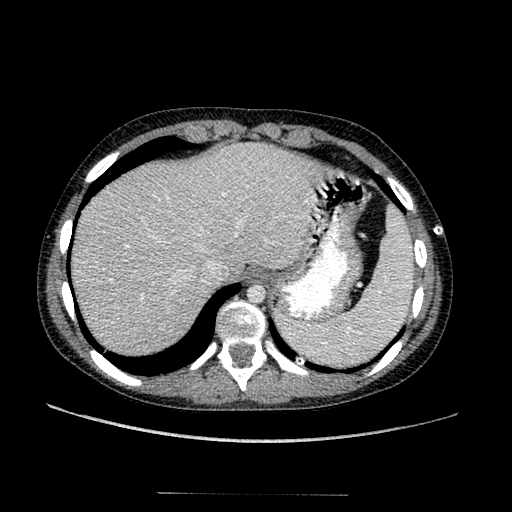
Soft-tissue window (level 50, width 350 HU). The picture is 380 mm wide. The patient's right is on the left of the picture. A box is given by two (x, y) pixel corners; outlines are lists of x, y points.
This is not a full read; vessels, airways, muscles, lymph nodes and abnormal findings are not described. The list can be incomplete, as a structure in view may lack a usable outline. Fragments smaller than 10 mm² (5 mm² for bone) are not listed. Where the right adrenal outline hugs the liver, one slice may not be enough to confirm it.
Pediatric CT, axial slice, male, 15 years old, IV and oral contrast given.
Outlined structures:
The spinal canal is at (228, 343)-(255, 363). Right lung: outline (165, 136) (178, 138) (184, 142) (189, 143) (191, 146) (188, 148) (175, 147) (169, 149) (120, 173) (105, 183) (86, 201) (84, 201) (86, 193) (91, 185) (112, 165) (147, 142) (157, 138) (163, 138); (84, 328)-(94, 343); outline (233, 284) (239, 285) (239, 290) (230, 295) (218, 307) (215, 312) (211, 338) (203, 351) (192, 361) (170, 371) (160, 370) (158, 373) (145, 375) (127, 371) (108, 358) (109, 354) (124, 358) (145, 358) (147, 356) (155, 358) (183, 340) (210, 299) (219, 290). Left lung: outline (272, 330) (276, 332) (285, 345) (293, 353) (291, 356) (288, 356) (284, 353) (276, 344); outline (377, 177) (386, 184) (394, 198) (392, 198) (385, 191) (384, 186) (376, 180). Esophagus at (242, 269)-(270, 286). Liver: outline (237, 142) (279, 146) (335, 168) (306, 186) (306, 230) (296, 259) (282, 268) (246, 263) (239, 278) (218, 286) (186, 332) (163, 349) (132, 356) (106, 348) (88, 327) (72, 282) (76, 229) (88, 203) (114, 179) (142, 164) (190, 159). The spleen is at outline (388, 203) (402, 213) (413, 245) (413, 286) (405, 320) (394, 337) (363, 363) (331, 367) (311, 361) (281, 337) (273, 311) (303, 322) (324, 324) (355, 305) (373, 277) (380, 241) (387, 231). Stomach: outline (331, 173) (351, 175) (360, 180) (368, 191) (365, 205) (353, 224) (362, 269) (351, 286) (346, 305) (340, 311) (323, 321) (309, 321) (280, 310) (272, 300) (271, 287) (274, 275) (292, 266) (303, 251) (308, 232) (310, 185). Skeleton: (59, 220)-(71, 252); outline (64, 282) (67, 284) (69, 288) (73, 301) (72, 318) (64, 304) (61, 292) (61, 288); outline (116, 153) (117, 155) (114, 161) (101, 174) (92, 180) (86, 180) (89, 172) (100, 161); outline (93, 350) (100, 354) (118, 370) (132, 378) (139, 380) (140, 383) (138, 385) (129, 385) (121, 382) (106, 373) (92, 359) (90, 353); outline (214, 343) (215, 349) (212, 354) (195, 369) (191, 369) (192, 365); outline (234, 302) (244, 302) (252, 305) (262, 314) (264, 321) (263, 332) (259, 338) (259, 342) (266, 357) (247, 379) (246, 388) (244, 390) (241, 389) (237, 381) (223, 366) (221, 360) (218, 357) (218, 354) (222, 350) (222, 347) (227, 338) (237, 338) (237, 341) (228, 345) (228, 353) (232, 361) (231, 365) (234, 368) (241, 369) (250, 367) (252, 365) (251, 360) (255, 352) (255, 345) (253, 343) (244, 341) (244, 339) (251, 338) (256, 334) (259, 323) (254, 315) (250, 318) (253, 321) (254, 320) (251, 323) (248, 323) (242, 317) (240, 317) (250, 313) (250, 311) (244, 306) (229, 307) (226, 309) (231, 303); outline (269, 342) (280, 354) (292, 363) (305, 370) (306, 373) (296, 374) (283, 369) (277, 360) (268, 351); outline (397, 342) (401, 342) (401, 347) (393, 359) (381, 369) (373, 373) (370, 373) (389, 349); outline (388, 178) (397, 182) (407, 192) (412, 201) (411, 209) (407, 208) (400, 201) (392, 189); (412, 287)-(423, 316); (414, 240)-(426, 266). The outer skin contour is at outline (197, 106) (281, 108) (342, 118) (378, 136) (411, 170) (443, 228) (453, 278) (451, 305) (443, 333) (432, 354) (411, 376) (383, 393) (325, 409) (206, 413) (154, 407) (122, 397) (85, 376) (57, 351) (40, 318) (36, 283) (44, 233) (66, 185) (94, 147) (123, 124) (161, 110).